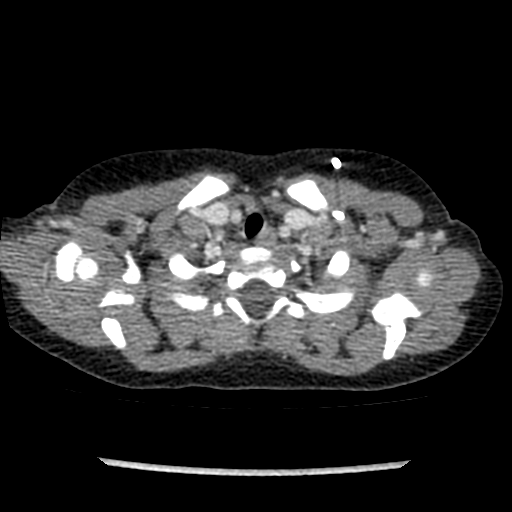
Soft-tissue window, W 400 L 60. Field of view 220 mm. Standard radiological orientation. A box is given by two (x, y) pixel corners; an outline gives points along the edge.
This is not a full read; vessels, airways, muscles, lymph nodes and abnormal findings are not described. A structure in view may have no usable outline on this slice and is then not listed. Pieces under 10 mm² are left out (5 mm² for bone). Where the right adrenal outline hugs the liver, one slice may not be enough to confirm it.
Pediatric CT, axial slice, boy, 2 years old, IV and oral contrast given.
On this slice:
Vertebral canal: (241, 280)-(272, 315)
Esophagus: (254, 228)-(276, 247)
Bone: (56, 242)-(97, 281); (100, 290)-(133, 306); (101, 317)-(125, 347); (122, 254)-(139, 283); outline (176, 254) (180, 254) (192, 266) (198, 269) (207, 268) (222, 260) (224, 262) (223, 270) (220, 273) (206, 272) (202, 270) (198, 271) (193, 276) (187, 279) (180, 278) (176, 276) (169, 267) (170, 258); (173, 294)-(207, 310); outline (206, 176) (212, 176) (221, 180) (226, 184) (228, 189) (224, 193) (195, 207) (185, 207) (183, 209) (179, 209) (178, 205) (181, 200); (215, 306)-(220, 313); (226, 297)-(249, 323); outline (269, 266) (273, 267) (272, 270) (274, 272) (280, 269) (285, 274) (285, 279) (281, 286) (274, 287) (264, 279) (259, 277) (251, 277) (245, 281) (241, 286) (234, 289) (230, 288) (227, 284) (228, 276) (233, 271) (245, 274) (257, 272); (240, 248)-(270, 263); (268, 297)-(303, 318); (287, 180)-(327, 210); (292, 262)-(298, 269); (297, 291)-(352, 313); (327, 251)-(349, 276); outline (395, 293) (399, 293) (408, 299) (420, 312) (420, 314) (415, 317) (408, 316) (403, 320) (405, 326) (404, 337) (393, 355) (387, 359) (383, 356) (386, 342) (386, 327) (374, 318) (372, 310) (381, 299) (388, 298); (418, 275)-(429, 286)
Body surface (skin): outline (186, 147) (216, 147) (250, 153) (303, 147) (343, 147) (377, 152) (403, 163) (419, 175) (445, 206) (472, 230) (495, 265) (502, 283) (502, 298) (488, 332) (471, 352) (447, 369) (408, 385) (370, 392) (130, 389) (93, 377) (25, 339) (14, 328) (1, 303) (1, 222) (47, 202) (81, 172) (103, 160) (143, 150)